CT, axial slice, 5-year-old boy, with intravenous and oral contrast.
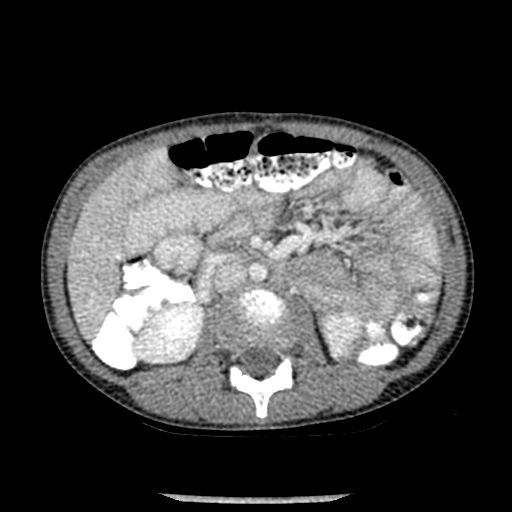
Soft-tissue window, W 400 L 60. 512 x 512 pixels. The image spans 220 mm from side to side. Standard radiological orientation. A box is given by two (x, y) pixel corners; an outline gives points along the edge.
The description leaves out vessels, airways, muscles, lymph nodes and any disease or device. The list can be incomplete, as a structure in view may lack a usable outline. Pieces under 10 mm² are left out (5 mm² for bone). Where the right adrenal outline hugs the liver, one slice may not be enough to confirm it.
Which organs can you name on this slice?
Liver, large intestine, small intestine, right kidney and duodenum.
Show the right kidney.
Outline (181, 303) (197, 304) (203, 308) (203, 320) (192, 352) (187, 357) (173, 362) (149, 363) (140, 360) (134, 353) (134, 344) (143, 327) (160, 311).
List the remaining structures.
- Liver: outline (133, 157) (136, 164) (120, 253) (118, 287) (97, 331) (88, 342) (77, 324) (71, 302) (67, 271) (70, 243) (80, 214) (92, 194) (107, 176)
- Large intestine: outline (140, 255) (147, 257) (163, 273) (186, 282) (195, 301) (167, 303) (147, 316) (139, 325) (132, 342) (135, 366) (131, 369) (119, 369) (102, 360) (95, 353) (92, 343) (122, 289) (121, 264); outline (240, 129) (289, 131) (322, 137) (355, 145) (357, 153) (354, 161) (346, 167) (332, 164) (298, 189) (272, 193) (253, 180) (249, 185) (232, 191) (202, 187) (173, 165) (166, 150) (167, 146) (181, 140); outline (414, 291) (427, 293) (435, 304) (432, 321) (421, 340) (412, 347) (401, 347) (397, 356) (387, 363) (380, 365) (359, 363) (356, 360) (358, 355) (371, 345) (367, 334) (368, 323) (376, 320) (384, 328) (386, 327)
- Small intestine: outline (159, 147) (165, 149) (173, 172) (183, 183) (224, 194) (251, 185) (266, 194) (293, 194) (332, 168) (348, 169) (359, 157) (380, 173) (387, 168) (395, 168) (418, 191) (433, 219) (441, 257) (441, 287) (435, 292) (411, 291) (386, 325) (378, 319) (369, 320) (366, 324) (368, 347) (353, 360) (338, 362) (298, 285) (297, 281) (308, 270) (308, 262) (301, 255) (328, 249) (340, 258) (345, 270) (353, 271) (354, 254) (376, 241) (355, 230) (336, 214) (323, 211) (312, 199) (306, 199) (288, 214) (269, 237) (254, 235) (246, 247) (222, 246) (208, 250) (200, 258) (190, 279) (164, 270) (150, 251) (124, 258) (137, 163) (143, 152)
- Duodenum: outline (223, 250) (251, 251) (277, 262) (300, 259) (306, 263) (306, 268) (298, 277) (282, 279) (256, 261) (252, 261) (247, 268) (233, 262) (225, 263) (216, 270) (213, 276) (210, 302) (203, 305) (197, 300) (194, 294) (193, 282) (196, 271) (207, 257)
- Bones: outline (286, 360) (290, 363) (291, 368) (291, 386) (273, 392) (268, 398) (266, 415) (262, 418) (259, 417) (256, 414) (256, 405) (253, 398) (248, 393) (239, 390) (232, 384) (230, 379) (231, 369) (235, 367) (243, 375) (247, 375) (250, 378) (261, 382) (271, 377) (277, 368); (242, 289)-(280, 323)
- Skin surface: outline (228, 112) (316, 114) (381, 130) (418, 150) (449, 186) (463, 215) (471, 243) (474, 269) (471, 308) (452, 353) (434, 374) (406, 395) (374, 411) (313, 426) (269, 431) (187, 429) (153, 421) (117, 404) (80, 376) (58, 349) (43, 307) (40, 258) (50, 213) (70, 175) (93, 152) (127, 134) (183, 118)